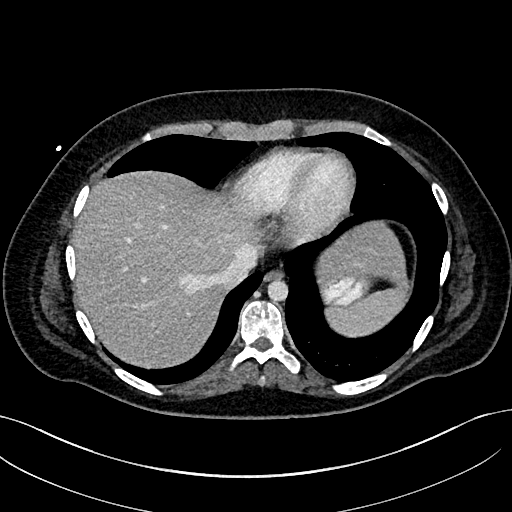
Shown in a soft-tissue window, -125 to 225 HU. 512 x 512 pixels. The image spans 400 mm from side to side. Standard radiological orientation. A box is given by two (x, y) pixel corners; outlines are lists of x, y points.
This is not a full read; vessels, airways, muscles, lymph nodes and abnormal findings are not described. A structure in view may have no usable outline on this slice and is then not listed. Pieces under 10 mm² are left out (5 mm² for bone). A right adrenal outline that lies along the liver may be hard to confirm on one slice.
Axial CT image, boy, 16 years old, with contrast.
Structures:
- Liver: outline (137, 171) (173, 174) (221, 195) (260, 237) (265, 250) (247, 276) (224, 296) (213, 328) (197, 353) (168, 367) (142, 367) (113, 354) (96, 333) (78, 292) (75, 236) (90, 193) (100, 182); outline (375, 220) (384, 222) (399, 242) (408, 281) (406, 284) (398, 286) (378, 275) (353, 271) (329, 271) (316, 274) (315, 267) (318, 258) (327, 248) (356, 226)
- Right lung: outline (174, 134) (213, 140) (253, 142) (255, 146) (212, 187) (205, 187) (178, 173) (159, 169) (135, 169) (116, 175) (109, 174) (112, 166) (135, 148) (151, 140); outline (256, 273) (261, 275) (261, 280) (243, 302) (231, 340) (223, 352) (206, 369) (193, 377) (174, 383) (148, 381) (127, 369) (127, 365) (144, 370) (164, 370) (185, 364) (196, 357) (212, 335) (226, 297) (249, 276)
- Heart: outline (277, 146) (335, 150) (348, 158) (355, 175) (347, 216) (328, 234) (294, 247) (263, 237) (233, 209) (227, 198) (232, 180) (246, 166)
- Vertebral canal: (255, 338)-(267, 349)
- Esophagus: outline (273, 270) (282, 271) (283, 277) (279, 279) (264, 281) (264, 276)
- Left lung: outline (331, 132) (368, 138) (400, 156) (431, 189) (447, 235) (439, 268) (437, 302) (432, 311) (394, 361) (360, 379) (336, 379) (321, 373) (296, 346) (286, 322) (290, 276) (284, 265) (288, 257) (302, 246) (331, 236) (354, 215) (351, 206) (358, 174) (352, 160) (334, 147) (299, 142) (301, 138) with a hole (372, 217) (397, 219) (413, 233) (418, 246) (414, 293) (404, 310) (383, 330) (366, 338) (346, 340) (334, 334) (323, 321) (317, 289) (307, 263) (315, 251) (346, 227)
- Stomach: outline (328, 273) (361, 274) (369, 279) (369, 287) (363, 296) (345, 305) (328, 305) (322, 298) (318, 282) (318, 277) (320, 275)
- Spleen: outline (395, 288) (405, 288) (408, 290) (407, 300) (393, 317) (371, 333) (360, 336) (344, 335) (330, 325) (324, 312) (327, 307) (344, 307) (376, 292)
- Bone: outline (68, 246) (70, 246) (74, 252) (75, 273) (72, 278) (70, 277) (68, 272) (66, 262) (66, 249); outline (86, 186) (88, 188) (88, 195) (86, 200) (77, 215) (74, 215) (74, 206) (78, 195); outline (78, 311) (83, 313) (91, 326) (94, 340) (92, 342) (85, 334) (76, 317) (76, 313); outline (117, 369) (121, 369) (151, 384) (160, 393) (150, 393) (131, 385) (124, 381) (116, 373) (115, 371); outline (256, 301) (268, 302) (278, 310) (283, 332) (281, 345) (298, 362) (299, 368) (297, 372) (292, 372) (276, 357) (269, 357) (260, 363) (253, 356) (250, 356) (232, 365) (235, 357) (247, 345) (242, 337) (240, 317) (246, 307) with a hole (258, 336) (267, 336) (274, 345) (264, 352) (260, 352) (247, 345); (255, 130)-(262, 137); outline (382, 374) (385, 375) (385, 378) (379, 384) (358, 393) (344, 394) (338, 392) (334, 388) (335, 386) (347, 382) (356, 382); outline (367, 128) (373, 130) (384, 137) (389, 143) (381, 143) (365, 135) (364, 134); outline (430, 316) (432, 318) (432, 324) (422, 342) (416, 349) (414, 349) (414, 339) (423, 323); outline (433, 184) (436, 184) (444, 193) (447, 201) (447, 209) (445, 212) (441, 209) (434, 195) (432, 190); outline (446, 252) (449, 253) (449, 267) (445, 278) (441, 284) (440, 273) (442, 269) (444, 255)
- Body surface (skin): outline (261, 88) (330, 88) (372, 96) (416, 116) (451, 145) (489, 201) (510, 241) (510, 310) (487, 356) (462, 371) (427, 379) (360, 409) (286, 419) (211, 419) (167, 415) (135, 407) (81, 383) (43, 373) (24, 354) (10, 328) (1, 304) (1, 265) (18, 223) (61, 158) (94, 127) (139, 102) (196, 90)